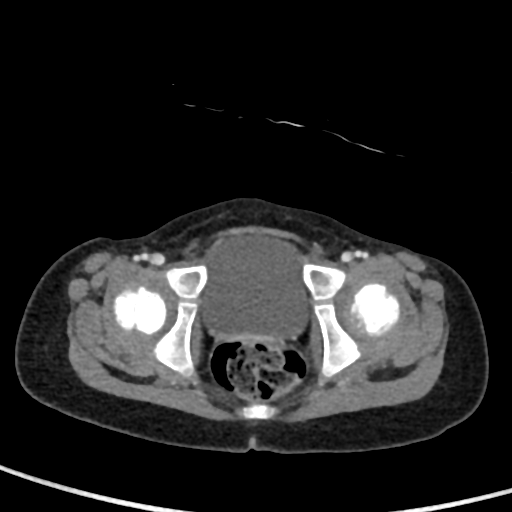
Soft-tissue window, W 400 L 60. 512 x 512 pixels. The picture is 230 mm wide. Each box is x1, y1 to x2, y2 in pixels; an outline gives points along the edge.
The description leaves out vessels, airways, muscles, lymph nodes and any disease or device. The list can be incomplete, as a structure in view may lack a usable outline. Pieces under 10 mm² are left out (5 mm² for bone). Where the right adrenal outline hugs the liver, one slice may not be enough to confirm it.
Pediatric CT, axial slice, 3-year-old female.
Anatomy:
| Organ or tissue | Where |
|---|---|
| Urinary bladder | outline [236, 235, 279, 238, 299, 251, 309, 313, 298, 335, 217, 336, 206, 327, 202, 310, 209, 279, 207, 255, 216, 241] |
| Rectum | outline [230, 339, 289, 342, 306, 358, 305, 376, 292, 390, 272, 401, 252, 402, 242, 399, 220, 387, 208, 367, 214, 344] |
| Right femoral head | outline [132, 286, 146, 287, 159, 294, 163, 299, 165, 320, 158, 330, 151, 333, 136, 329, 125, 330, 116, 321, 113, 310, 114, 300, 118, 293] |
| Left femoral head | outline [367, 283, 378, 283, 386, 286, 400, 304, 399, 317, 395, 325, 378, 337, 369, 337, 360, 332, 350, 320, 348, 314, 355, 293] |
| Other bones | outline [195, 266, 204, 268, 205, 282, 199, 292, 187, 300, 195, 307, 189, 336, 191, 365, 179, 371, 163, 363, 157, 357, 155, 349, 160, 340, 173, 327, 178, 316, 178, 308, 186, 300, 172, 287, 167, 275, 171, 270, 177, 268]; x1=246 y1=406 x2=273 y2=417; outline [309, 264, 333, 268, 340, 271, 344, 275, 344, 279, 341, 285, 330, 297, 325, 299, 317, 299, 306, 284, 304, 280, 304, 268]; outline [322, 304, 329, 304, 332, 306, 337, 323, 354, 342, 359, 354, 351, 363, 329, 375, 323, 370, 324, 339, 320, 322, 316, 314, 316, 308] |
| Outer skin contour | outline [240, 197, 268, 200, 329, 216, 370, 236, 431, 256, 452, 268, 473, 295, 487, 342, 487, 384, 475, 410, 435, 437, 389, 449, 299, 455, 232, 453, 165, 445, 117, 433, 55, 411, 26, 391, 15, 365, 16, 337, 35, 286, 58, 258, 86, 241, 138, 236, 193, 210] |